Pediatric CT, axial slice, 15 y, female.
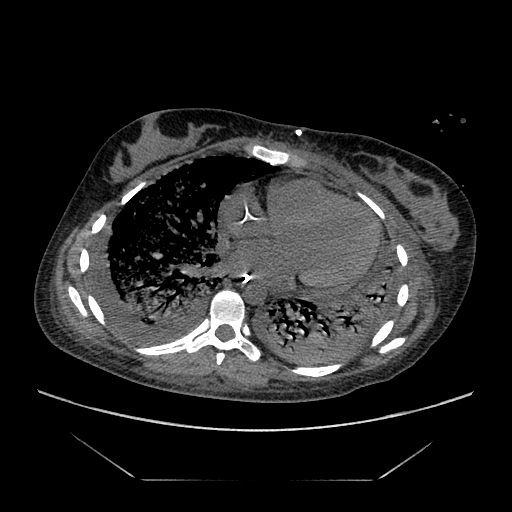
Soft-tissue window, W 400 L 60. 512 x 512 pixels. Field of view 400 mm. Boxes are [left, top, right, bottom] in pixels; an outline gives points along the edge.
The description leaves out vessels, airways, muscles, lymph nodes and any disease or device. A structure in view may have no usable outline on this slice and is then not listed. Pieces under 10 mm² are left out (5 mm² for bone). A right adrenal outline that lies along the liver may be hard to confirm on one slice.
Structures:
| Label | Position |
|---|---|
| Spinal canal | [215, 324, 233, 340] |
| Right lung | outline 209,156 253,158 264,162 267,171 238,183 219,202 215,218 206,231 208,236 194,250 200,255 199,259 160,263 156,269 143,272 131,265 113,271 108,252 112,224 126,203 173,170 with a hole 198,212 203,218 200,223 196,220 with a hole 155,250 163,255 159,260 150,255 |
| Heart | outline 288,174 315,178 363,202 377,218 380,241 375,257 366,272 343,291 322,297 274,291 254,269 227,263 218,254 218,214 222,201 241,186 |
| Esophagus | [231, 269, 254, 288] |
| Right breast | outline 170,109 233,112 245,118 247,127 238,137 202,145 148,167 114,190 102,190 90,182 88,169 114,133 140,118 |
| Left breast | outline 343,134 379,140 417,156 445,173 462,191 472,213 474,245 471,252 454,262 435,258 394,202 337,158 334,144 |
| Bones | outline 71,287 78,293 81,303 85,310 85,314 81,313 70,297 68,290; [80, 250, 88, 270]; outline 89,297 92,297 94,299 101,310 103,314 102,322 100,322 92,312 88,303; [92, 215, 105, 232]; outline 142,183 142,187 128,200 125,202 122,201 123,197 128,192; outline 226,290 234,292 241,299 243,304 241,327 245,326 248,329 248,333 243,336 258,350 259,356 257,359 251,359 238,348 220,349 211,344 204,345 194,351 181,349 157,355 149,355 139,351 141,348 159,346 178,340 193,331 205,320 209,320 214,297 with a hole 222,323 228,323 235,332 234,337 225,342 220,341 214,335 216,328; [216, 353, 223, 363]; outline 256,146 275,152 282,152 287,155 287,159 282,163 272,164 253,153 253,149; [295, 365, 337, 376]; outline 361,194 371,200 382,211 382,217 378,215 370,207 361,197; outline 389,321 392,322 390,331 380,342 374,345 372,341 375,335 382,326; outline 397,338 403,339 403,342 400,345 389,349 385,352 382,352 380,350 383,346; [396, 246, 407, 264]; [398, 285, 408, 305] |
| Skin surface | outline 174,108 227,110 276,124 369,136 419,156 446,173 461,189 471,207 475,222 475,255 463,299 445,330 427,351 394,377 341,397 301,403 251,403 183,395 140,385 86,363 52,343 36,317 34,288 40,263 64,211 94,157 114,133 146,114 |